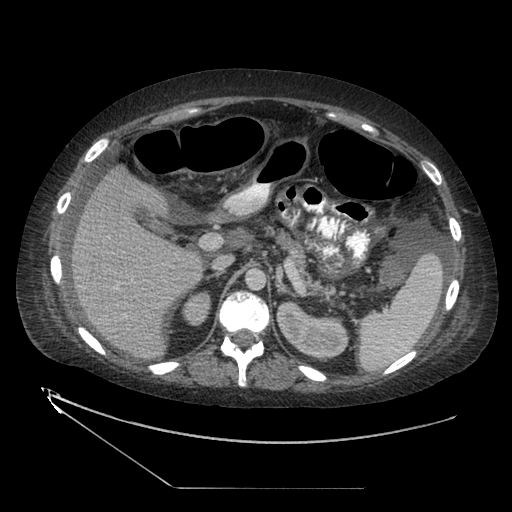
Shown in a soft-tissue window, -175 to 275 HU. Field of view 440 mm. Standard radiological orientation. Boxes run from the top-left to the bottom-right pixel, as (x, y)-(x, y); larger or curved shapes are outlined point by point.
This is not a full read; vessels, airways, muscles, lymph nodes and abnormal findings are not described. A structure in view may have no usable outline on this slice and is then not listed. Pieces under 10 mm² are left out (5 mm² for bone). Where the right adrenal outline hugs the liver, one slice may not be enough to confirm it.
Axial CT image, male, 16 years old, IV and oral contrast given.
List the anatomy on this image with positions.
- Spinal canal: (234, 329)-(254, 346)
- Liver: outline (117, 164) (160, 192) (167, 202) (167, 217) (137, 209) (136, 222) (148, 233) (194, 252) (202, 263) (199, 281) (165, 312) (161, 325) (164, 350) (152, 358) (136, 357) (107, 342) (87, 319) (72, 280) (71, 250) (80, 216) (96, 185); about 115.4 cm² on this slice
- Gallbladder: outline (141, 212) (149, 214) (177, 229) (181, 234) (180, 236) (167, 236) (147, 227) (142, 222) (142, 218) (140, 216); about 3.6 cm² on this slice
- Spleen: outline (427, 252) (434, 252) (438, 256) (442, 268) (439, 299) (429, 323) (401, 356) (374, 371) (364, 370) (359, 361) (362, 317) (369, 312) (385, 309) (407, 281) (419, 259); about 39.0 cm² on this slice
- Stomach: outline (293, 137) (305, 138) (308, 142) (309, 161) (306, 167) (297, 175) (279, 182) (266, 203) (255, 213) (243, 218) (233, 218) (223, 214) (218, 207) (220, 200) (246, 183) (258, 171) (276, 143); about 23.9 cm² on this slice
- Pancreas: outline (279, 229) (284, 230) (299, 245) (305, 254) (307, 269) (316, 278) (327, 284) (331, 289) (330, 291) (313, 292) (306, 286) (296, 269) (293, 258) (276, 241) (274, 235) (275, 232); about 7.7 cm² on this slice
- Duodenum: (204, 209)-(227, 222); about 1.6 cm² on this slice
- Small intestine: outline (294, 182) (309, 182) (335, 200) (359, 202) (375, 211) (385, 228) (358, 269) (336, 277) (321, 275) (312, 255) (278, 218) (274, 197) (280, 188); about 48.8 cm² on this slice
- Large intestine: outline (239, 113) (261, 119) (269, 129) (263, 149) (241, 167) (215, 174) (177, 171) (149, 175) (131, 162) (132, 141) (145, 130) (209, 123); outline (335, 125) (355, 130) (408, 157) (417, 168) (416, 187) (400, 198) (384, 202) (363, 201) (338, 194) (324, 177) (316, 156) (318, 136); (379, 253)-(406, 287); about 94.6 cm² on this slice
- Right adrenal gland: (204, 271)-(221, 285)
- Right kidney: (182, 292)-(210, 325); about 5.5 cm² on this slice
- Left kidney: outline (285, 301) (295, 302) (314, 317) (339, 318) (344, 324) (348, 335) (348, 342) (344, 350) (332, 357) (313, 357) (302, 353) (294, 347) (281, 331) (276, 318) (278, 306); about 20.3 cm² on this slice
- Skeleton: (50, 255)-(62, 283); (56, 192)-(71, 213); outline (80, 327) (85, 329) (99, 342) (105, 352) (104, 354) (96, 351) (82, 338) (78, 332) (78, 328); outline (102, 139) (107, 140) (106, 147) (91, 161) (85, 161) (84, 158) (88, 150) (96, 142); (149, 361)-(178, 374); (218, 292)-(269, 337); outline (226, 336) (243, 353) (250, 349) (254, 344) (260, 341) (263, 344) (262, 353) (254, 357) (246, 365) (245, 385) (243, 386) (239, 385) (238, 383) (238, 365) (236, 360) (233, 357) (224, 354) (221, 349) (221, 345); outline (301, 365) (308, 366) (317, 370) (324, 375) (325, 379) (322, 381) (315, 381) (310, 379) (300, 370) (299, 367); (361, 123)-(372, 131); outline (408, 351) (415, 352) (415, 355) (411, 360) (394, 371) (386, 374) (384, 373) (384, 371) (394, 361); outline (427, 162) (432, 164) (439, 172) (441, 176) (441, 182) (439, 184) (436, 184) (424, 170) (422, 166) (432, 173) (434, 171); (445, 280)-(458, 309); (449, 218)-(461, 240)
- Outer skin contour: outline (219, 68) (289, 70) (342, 80) (398, 104) (439, 141) (460, 170) (481, 211) (497, 272) (495, 326) (488, 343) (469, 366) (418, 393) (373, 405) (333, 409) (235, 409) (178, 403) (130, 391) (55, 361) (35, 347) (24, 329) (18, 309) (16, 268) (30, 206) (50, 167) (72, 137) (117, 100) (169, 78)